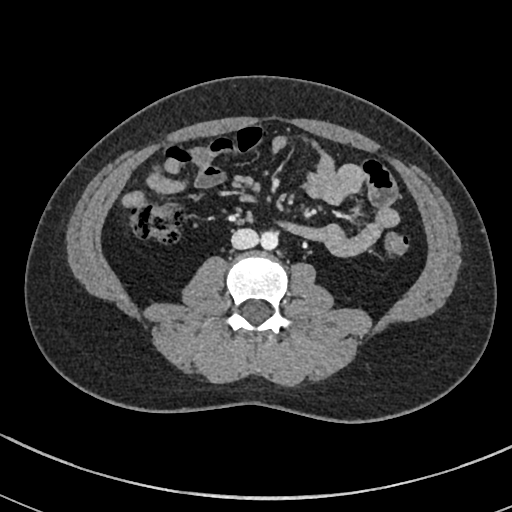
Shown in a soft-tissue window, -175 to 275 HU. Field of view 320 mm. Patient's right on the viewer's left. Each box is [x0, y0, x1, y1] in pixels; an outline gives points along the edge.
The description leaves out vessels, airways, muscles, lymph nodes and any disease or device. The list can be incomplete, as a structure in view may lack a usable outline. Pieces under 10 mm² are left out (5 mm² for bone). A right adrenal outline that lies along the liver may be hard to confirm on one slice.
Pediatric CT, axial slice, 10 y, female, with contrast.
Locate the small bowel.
At [121, 190, 146, 207]; outline 251,125 260,125 264,129 264,137 258,145 245,153 222,153 212,161 213,166 221,168 227,174 228,178 222,183 207,188 194,187 193,182 198,165 190,161 175,174 163,173 164,176 173,180 185,179 187,185 181,191 160,194 146,185 146,178 151,167 166,158 163,153 165,146 172,143 188,149 204,146 217,136 234,133 240,128; [271, 134, 289, 153]; outline 303,133 309,134 333,156 336,170 346,162 359,166 365,158 372,156 382,161 393,174 399,192 390,207 399,214 400,221 393,227 386,227 377,241 365,251 349,257 336,257 323,241 305,238 275,223 276,219 282,219 313,228 337,224 350,238 372,223 378,211 370,202 365,179 359,191 350,194 338,206 312,198 304,192 302,184 305,173 317,169 320,155 302,139; area 40.5 cm².
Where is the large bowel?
At [128, 201, 185, 245]; [382, 231, 410, 258]; area 10.7 cm².
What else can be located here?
Bone: outline 249,257 268,259 277,263 285,272 287,279 286,290 279,300 277,311 289,323 285,326 281,325 277,333 270,328 265,330 257,328 276,311 269,301 263,298 249,297 236,304 228,289 227,278 229,271 240,260; outline 235,313 241,316 253,327 253,329 248,330 240,327 235,330 228,322 228,319
Body surface (skin): outline 254,75 318,82 379,106 421,135 449,165 473,200 487,234 495,271 497,298 493,326 475,365 451,390 432,403 398,417 367,423 326,421 258,405 152,413 120,407 82,391 65,379 38,347 26,314 26,263 40,217 61,181 105,135 156,100 210,80